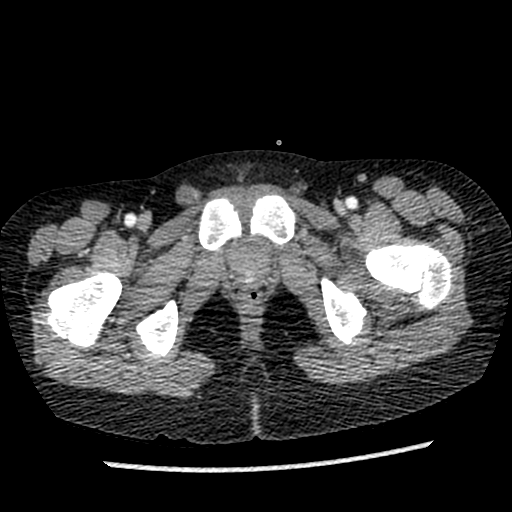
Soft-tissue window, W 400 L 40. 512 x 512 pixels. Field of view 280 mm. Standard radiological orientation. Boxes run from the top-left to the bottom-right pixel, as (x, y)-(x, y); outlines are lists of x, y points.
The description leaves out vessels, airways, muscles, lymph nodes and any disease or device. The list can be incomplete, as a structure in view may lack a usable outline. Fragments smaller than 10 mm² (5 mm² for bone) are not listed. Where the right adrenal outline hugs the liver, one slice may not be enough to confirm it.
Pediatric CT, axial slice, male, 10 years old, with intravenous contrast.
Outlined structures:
| Structure | Location |
|---|---|
| Bladder | outline (241, 235) (260, 235) (269, 241) (272, 251) (272, 268) (270, 273) (261, 277) (249, 278) (236, 278) (230, 273) (225, 263) (225, 248) (231, 240) |
| Rectum | outline (244, 286) (253, 286) (260, 288) (263, 292) (261, 305) (255, 312) (245, 312) (241, 309) (238, 303) (236, 295) (237, 290) (240, 287) |
| Upper right femur | outline (103, 274) (115, 277) (120, 283) (121, 291) (104, 319) (96, 341) (90, 346) (78, 345) (68, 340) (51, 323) (48, 297) (55, 289) |
| Upper left femur | outline (416, 245) (437, 250) (447, 259) (450, 266) (447, 294) (441, 302) (431, 308) (424, 306) (418, 300) (418, 290) (409, 292) (377, 280) (371, 275) (366, 265) (368, 253) (375, 248) |
| Remaining bones | outline (172, 300) (175, 303) (178, 316) (174, 342) (172, 347) (165, 355) (150, 355) (152, 353) (142, 342) (136, 327) (144, 319) (162, 309) (168, 302); outline (222, 198) (227, 200) (236, 212) (241, 229) (239, 234) (229, 237) (215, 249) (208, 249) (201, 244) (199, 239) (203, 211) (209, 202); outline (272, 195) (279, 196) (284, 200) (294, 218) (293, 234) (291, 238) (283, 243) (277, 243) (262, 232) (253, 232) (250, 227) (253, 209) (256, 202) (265, 196); outline (324, 278) (340, 290) (344, 292) (352, 292) (366, 312) (362, 318) (359, 332) (351, 338) (351, 342) (348, 344) (344, 343) (334, 334) (326, 318) (327, 315) (323, 305) (322, 294) (322, 281) |
| Body surface (skin) | outline (238, 150) (282, 150) (321, 160) (432, 160) (447, 164) (476, 182) (510, 222) (511, 272) (510, 298) (499, 332) (489, 359) (475, 382) (431, 409) (392, 423) (283, 443) (250, 441) (226, 447) (206, 447) (169, 439) (131, 441) (82, 429) (62, 420) (46, 402) (26, 368) (1, 298) (1, 225) (25, 202) (48, 190) (143, 178) (192, 158) |